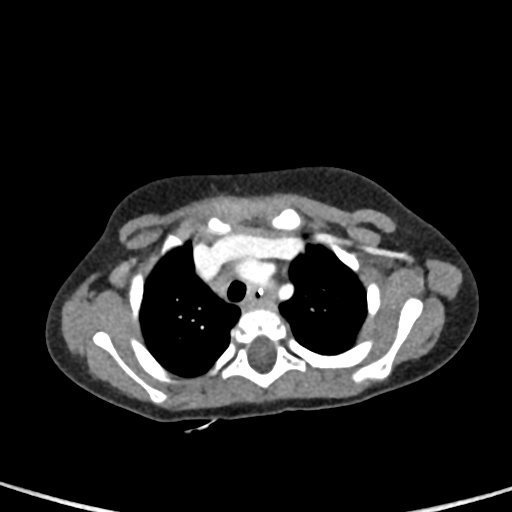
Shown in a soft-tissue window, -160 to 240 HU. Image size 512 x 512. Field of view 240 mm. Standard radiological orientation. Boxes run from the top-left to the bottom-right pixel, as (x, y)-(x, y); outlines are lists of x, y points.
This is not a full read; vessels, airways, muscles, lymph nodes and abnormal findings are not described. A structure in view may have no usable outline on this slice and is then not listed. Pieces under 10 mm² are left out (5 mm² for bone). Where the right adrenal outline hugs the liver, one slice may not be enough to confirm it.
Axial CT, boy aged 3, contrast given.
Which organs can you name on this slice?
Right lung, esophagus, spinal canal and left lung.
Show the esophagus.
At (247, 284)-(276, 304); 1.0 cm².
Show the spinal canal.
At (249, 337)-(276, 372).
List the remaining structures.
Right lung: outline (185, 244) (190, 248) (196, 276) (217, 297) (234, 304) (239, 310) (237, 320) (229, 329) (229, 342) (225, 349) (206, 371) (191, 376) (170, 371) (152, 354) (140, 322) (144, 288) (152, 271) (170, 252); 18.2 cm²
Left lung: outline (305, 233) (329, 248) (354, 271) (366, 291) (367, 316) (359, 337) (352, 347) (335, 355) (316, 353) (297, 342) (278, 308) (293, 292) (288, 266) (303, 249); 16.0 cm²
Bones: outline (98, 332) (103, 332) (109, 337) (111, 344) (118, 357) (136, 376) (151, 388) (161, 392) (165, 396) (165, 398) (161, 401) (154, 401) (147, 390) (127, 373) (117, 360) (106, 349) (96, 344) (93, 340) (93, 337); (130, 275)-(142, 316); outline (133, 340) (139, 343) (150, 354) (160, 366) (164, 372) (165, 377) (168, 380) (158, 379) (143, 368) (134, 351) (132, 345); (163, 236)-(180, 250); (209, 218)-(227, 230); (216, 344)-(234, 369); outline (279, 347) (282, 347) (294, 358) (302, 361) (304, 363) (305, 369) (287, 369) (266, 386) (262, 386) (243, 375) (235, 374) (223, 377) (222, 373) (234, 362) (240, 350) (245, 351) (247, 363) (255, 372) (259, 374) (269, 373) (276, 363) (277, 350); (233, 310)-(285, 342); (272, 209)-(299, 229); outline (291, 340) (293, 340) (300, 346) (315, 354) (328, 357) (343, 354) (364, 342) (370, 342) (371, 345) (366, 355) (360, 361) (353, 365) (346, 367) (318, 367) (312, 365) (296, 353) (290, 347); (332, 244)-(358, 269); outline (412, 298) (421, 302) (422, 309) (395, 353) (391, 362) (389, 372) (382, 378) (365, 377) (359, 381) (356, 381) (353, 376) (359, 370) (381, 359) (390, 350) (397, 336) (401, 311) (405, 303); (367, 284)-(379, 314)
Skin surface: outline (303, 165) (338, 167) (370, 179) (435, 227) (462, 255) (477, 288) (477, 316) (464, 343) (443, 365) (413, 383) (350, 405) (199, 422) (159, 421) (139, 415) (92, 394) (59, 368) (46, 341) (46, 321) (51, 304) (67, 276) (126, 196) (152, 180) (174, 174)